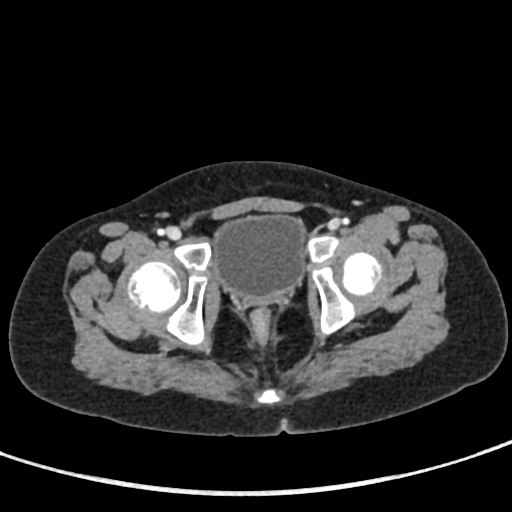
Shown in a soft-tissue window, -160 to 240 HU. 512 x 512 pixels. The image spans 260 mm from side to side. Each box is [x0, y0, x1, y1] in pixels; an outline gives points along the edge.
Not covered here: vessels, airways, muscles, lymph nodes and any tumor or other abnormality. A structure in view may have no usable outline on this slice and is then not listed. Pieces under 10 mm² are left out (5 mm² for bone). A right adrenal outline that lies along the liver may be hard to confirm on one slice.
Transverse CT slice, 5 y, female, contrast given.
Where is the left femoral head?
At [343, 253, 380, 295].
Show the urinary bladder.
Outline 270,215 287,215 302,223 303,273 292,288 281,294 246,297 227,287 218,275 214,238 227,222.
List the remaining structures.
Right femoral head: [127, 262, 180, 312]
Rectum: [250, 306, 271, 347]
Other bones: [167, 276, 205, 343]; [174, 243, 210, 270]; [259, 390, 278, 401]; [309, 237, 337, 261]; outline 322,268 330,269 333,282 341,294 353,307 353,316 346,323 328,333 325,333 322,330 322,301 320,292 313,277 314,271 320,270
Outer skin contour: outline 243,160 280,161 323,170 403,196 454,221 483,254 510,313 510,347 498,367 479,383 398,417 339,431 267,438 198,437 138,429 66,413 29,391 12,364 8,333 16,294 42,247 70,224 121,204 175,176 210,164